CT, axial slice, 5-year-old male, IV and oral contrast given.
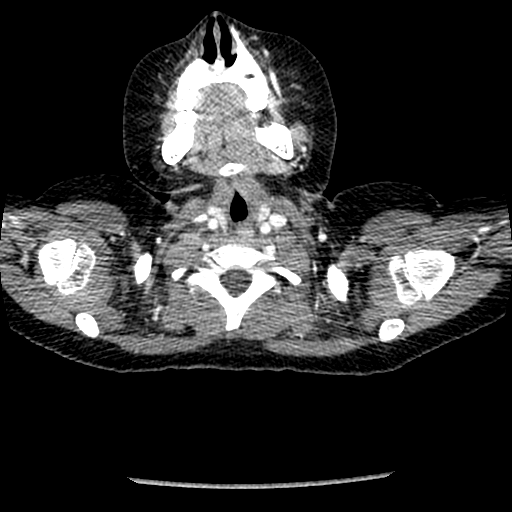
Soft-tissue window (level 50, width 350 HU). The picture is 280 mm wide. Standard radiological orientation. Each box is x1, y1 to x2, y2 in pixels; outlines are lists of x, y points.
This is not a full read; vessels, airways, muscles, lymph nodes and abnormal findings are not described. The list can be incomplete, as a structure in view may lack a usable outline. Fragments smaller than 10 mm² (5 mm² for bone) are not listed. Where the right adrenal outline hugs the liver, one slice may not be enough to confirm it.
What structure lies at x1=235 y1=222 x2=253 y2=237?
Esophagus.
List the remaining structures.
- Spinal canal: x1=222 y1=270 x2=250 y2=294
- Bones: x1=38 y1=239 x2=94 y2=294; x1=75 y1=313 x2=98 y2=336; x1=134 y1=254 x2=151 y2=283; outline [236, 38, 254, 61, 264, 79, 267, 89, 265, 105, 253, 111, 247, 103, 247, 92, 234, 81, 211, 81, 199, 87, 190, 110, 195, 114, 195, 121, 191, 126, 193, 131, 191, 145, 179, 159, 168, 163, 164, 159, 162, 147, 177, 126, 176, 117, 181, 111, 177, 109, 176, 104, 183, 99, 178, 96, 181, 78, 198, 59, 207, 64, 214, 63, 221, 55, 223, 64, 231, 68, 238, 58]; x1=172 y1=268 x2=183 y2=279; outline [204, 270, 212, 272, 219, 280, 222, 287, 233, 298, 240, 296, 247, 290, 257, 271, 261, 271, 271, 276, 275, 282, 248, 306, 248, 309, 243, 314, 237, 327, 226, 329, 227, 316, 224, 307, 206, 289, 197, 284, 192, 285, 187, 281, 193, 274]; outline [228, 244, 236, 246, 240, 244, 247, 245, 253, 248, 261, 256, 270, 256, 272, 259, 267, 257, 261, 257, 250, 267, 242, 267, 237, 263, 224, 266, 218, 263, 210, 255, 208, 255, 210, 252, 218, 249, 221, 246, 226, 246]; x1=219 y1=163 x2=245 y2=175; x1=257 y1=124 x2=292 y2=158; x1=274 y1=267 x2=300 y2=284; x1=327 y1=266 x2=347 y2=300; x1=379 y1=319 x2=404 y2=340; outline [421, 250, 443, 251, 452, 257, 454, 267, 445, 283, 429, 299, 427, 300, 424, 297, 418, 303, 405, 304, 398, 298, 396, 293, 397, 290, 389, 269, 390, 262, 394, 256, 405, 261, 407, 253, 419, 253]
- Skin surface: outline [216, 19, 234, 20, 284, 34, 300, 42, 317, 59, 327, 77, 336, 113, 336, 141, 330, 176, 334, 188, 344, 189, 379, 181, 403, 182, 439, 198, 494, 198, 508, 209, 510, 298, 495, 321, 399, 368, 369, 375, 219, 369, 115, 372, 67, 359, 29, 341, 14, 329, 1, 299, 1, 211, 16, 196, 33, 196, 78, 176, 120, 171, 124, 166, 123, 102, 134, 68, 152, 50]